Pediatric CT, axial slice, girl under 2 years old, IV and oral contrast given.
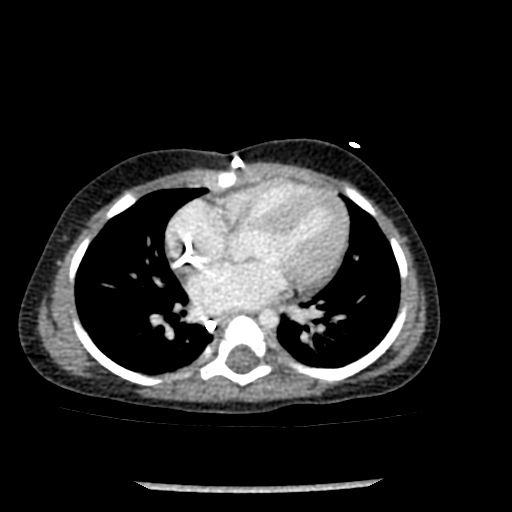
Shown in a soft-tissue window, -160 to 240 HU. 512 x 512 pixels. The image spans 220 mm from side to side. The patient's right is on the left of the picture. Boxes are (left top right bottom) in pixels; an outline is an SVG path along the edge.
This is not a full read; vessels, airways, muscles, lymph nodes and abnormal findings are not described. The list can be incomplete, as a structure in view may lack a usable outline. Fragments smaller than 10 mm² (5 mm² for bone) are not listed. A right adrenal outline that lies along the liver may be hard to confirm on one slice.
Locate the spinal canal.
At (226 344 258 374).
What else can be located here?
Right lung: outline M183 188H200L203 192L178 207L167 220L163 231V253L186 301H175L165 313H149L147 321L151 330L161 327L162 335L169 343L176 338L177 329L181 326L196 325L211 338L193 359L177 367L158 372L130 369L101 350L82 323L76 304L78 269L89 246L111 219L152 192Z with a hole M152 275L160 277L166 286L158 288L151 279Z; 26.7 cm²
Heart: outline M272 178H289L319 186L330 190L341 200L348 216V234L335 271L319 290L303 299L277 303L252 313H211L203 310L186 292L168 260L165 233L170 220L193 200L225 194Z; 35.8 cm²
Esophagus: (203 315 224 334)
Left lung: outline M348 201L374 219L391 248L399 273L398 306L384 336L363 355L336 367L309 365L295 358L280 343L278 326L284 317L296 322L302 327L299 338L305 343L314 333L326 328L329 318L312 300L336 274L348 248Z; 18.3 cm²
Bones: (70 239 88 277); outline M75 322L86 334L95 347L112 362L126 370L146 378L156 379L160 381L150 385L141 384L126 379L104 366L88 351L78 337L74 326Z; (107 194 134 217); outline M242 315L251 319L263 333L262 340L265 345L264 352L259 356L247 344L239 343L228 352L224 362L225 365L236 374H247L263 365L268 366L270 370L266 374L244 384L221 374L204 379L201 376L200 370L218 356L219 346L225 339V333L230 322L234 318Z; (218 172 235 187); outline M404 309V320L393 341L373 361L356 372L341 379L326 380L301 372L295 367V365H297L309 369H338L356 362L370 353L381 343Z; (347 189 374 213); (391 239 407 276)
Skin surface: outline M283 139L320 140L351 152L377 174L411 221L433 270L440 310L435 345L414 377L400 387L376 396L330 404L299 405L262 414L224 415L187 413L91 397L60 387L35 369L20 340V307L56 222L84 186L114 165L151 151H227Z